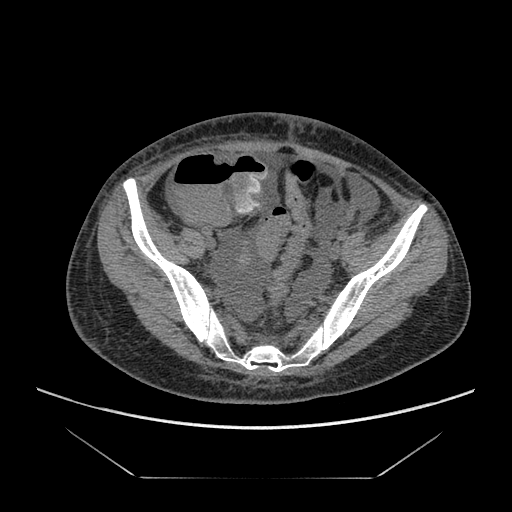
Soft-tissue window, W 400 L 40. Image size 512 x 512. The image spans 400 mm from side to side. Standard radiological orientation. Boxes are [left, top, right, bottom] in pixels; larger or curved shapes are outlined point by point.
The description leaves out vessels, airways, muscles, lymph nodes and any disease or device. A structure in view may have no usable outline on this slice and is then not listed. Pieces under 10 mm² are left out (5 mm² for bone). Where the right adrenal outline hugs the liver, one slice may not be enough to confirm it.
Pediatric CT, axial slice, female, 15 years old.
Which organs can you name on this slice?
Small intestine and large intestine.
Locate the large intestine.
Outline 205,150 221,154 233,173 233,178 221,185 231,214 229,222 223,227 192,224 176,208 172,196 172,170 177,161 188,154; outline 298,158 311,160 317,167 311,180 299,184 309,212 311,235 282,302 274,308 268,298 269,281 292,229 292,215 284,198 284,172 286,164 290,160.
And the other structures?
Small intestine: outline 244,151 255,154 264,162 268,169 268,178 262,207 258,211 241,215 238,214 235,209 233,191 235,176 231,156; outline 278,203 284,204 287,208 290,217 290,227 280,244 275,260 272,263 268,263 264,261 258,254 255,245 255,238 265,216
Bones: outline 129,179 135,182 143,221 153,244 165,259 185,269 200,285 230,349 241,359 259,346 272,346 287,357 299,352 324,324 349,281 382,258 420,206 426,209 402,260 370,286 348,326 326,348 304,365 290,365 275,371 271,368 275,368 277,363 268,361 270,355 264,354 262,360 251,362 255,366 253,369 248,369 220,357 186,324 165,272 134,239 130,205 124,188
Skin surface: outline 248,112 293,114 340,128 381,152 436,199 449,220 463,255 471,293 465,326 448,347 404,373 359,391 299,403 236,405 186,399 145,385 104,360 80,338 68,312 66,276 80,229 107,179 137,152 177,130 211,118